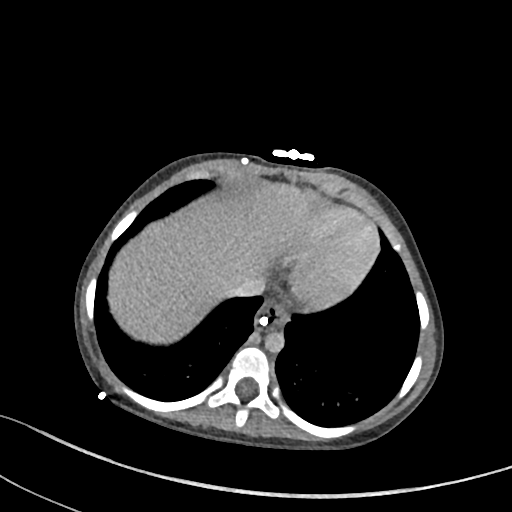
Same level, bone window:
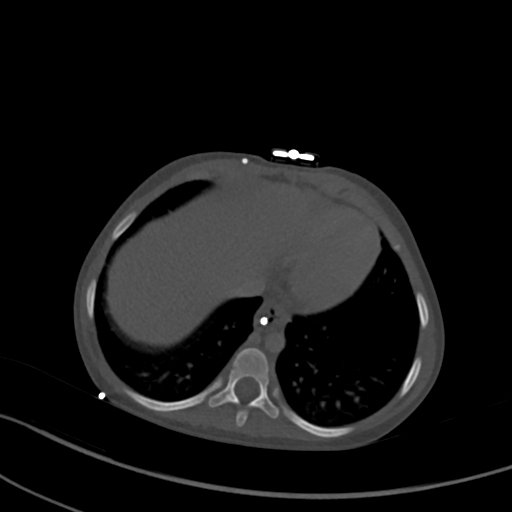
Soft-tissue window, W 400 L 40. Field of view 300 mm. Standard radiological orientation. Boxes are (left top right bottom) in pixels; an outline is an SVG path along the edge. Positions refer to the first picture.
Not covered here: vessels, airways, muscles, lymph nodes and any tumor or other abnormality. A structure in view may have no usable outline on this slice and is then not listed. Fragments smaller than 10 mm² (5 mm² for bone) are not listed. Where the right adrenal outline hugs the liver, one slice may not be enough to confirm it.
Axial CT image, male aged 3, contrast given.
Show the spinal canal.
At (235 377 259 401).
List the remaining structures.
- Right lung: outline M104 271V311L112 322L111 328L129 343L148 352L179 344L229 300L258 296L262 301L253 314L252 331L221 370L198 393L183 399L163 401L139 393L125 383L112 370L102 352L94 320V301L98 279Z; outline M194 180L205 181L210 185L182 205L173 210L169 209L165 214L146 222L128 237L115 250L110 259H108L114 243L132 225L140 213L151 202H153L167 190L185 182H191Z; about 35.1 cm² on this slice
- Left lung: outline M383 237L405 269L417 307L419 330L413 360L399 388L382 407L351 423L317 425L299 415L282 392L276 361L286 345L284 329L295 314L308 316L325 312L352 296L374 267L382 251Z; about 55.0 cm² on this slice
- Heart: outline M326 199L353 206L372 219L378 230L379 251L349 296L318 311L298 313L275 294L271 277L285 247Z; about 29.1 cm² on this slice
- Esophagus: (254 298 286 333); about 3.1 cm² on this slice
- Liver: outline M274 182L299 186L323 197L288 238L264 279L243 282L232 297L217 303L192 330L172 342L143 343L119 327L108 298V273L116 255L132 237L150 223L211 192Z; about 68.6 cm² on this slice
- Skeleton: (86 281 95 316); (112 213 134 238); outline M218 380L221 382L220 385L211 391L199 403L182 409H176L171 411H157L151 409L139 403L128 394L129 391L158 402H178L200 394Z; outline M247 348L259 350L267 361V396L278 410V414L275 417L270 416L258 407L250 406V402L259 395L260 386L257 381L249 375L241 377L234 386V392L238 399L236 403L226 402L213 407L208 403L212 396L227 385L236 357L241 351Z; (236 410 247 425); (274 388 277 395); outline M284 409L289 410L306 422L321 428L350 429L348 432L335 437H321L306 431L294 423L285 414Z; outline M416 359H419L421 362V366L417 377L409 389L402 394V387Z; (417 294 428 326)
- Outer skin contour: outline M210 152L252 155L278 165L308 169L328 166L351 172L378 188L405 220L437 299L443 327V352L437 375L422 400L402 421L377 439L344 449H278L228 443L149 421L113 404L102 390H98L82 358L74 321L76 287L82 266L113 215L148 178L176 160Z